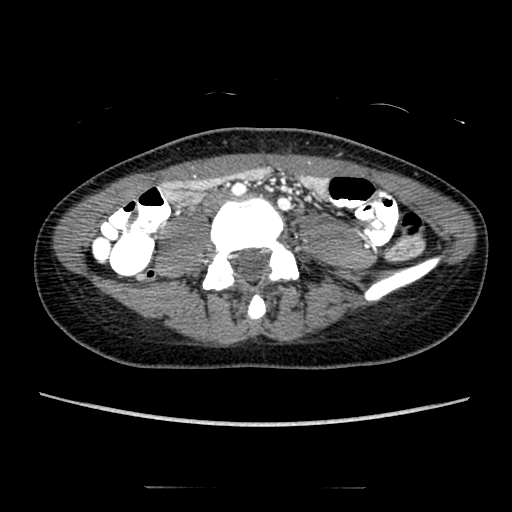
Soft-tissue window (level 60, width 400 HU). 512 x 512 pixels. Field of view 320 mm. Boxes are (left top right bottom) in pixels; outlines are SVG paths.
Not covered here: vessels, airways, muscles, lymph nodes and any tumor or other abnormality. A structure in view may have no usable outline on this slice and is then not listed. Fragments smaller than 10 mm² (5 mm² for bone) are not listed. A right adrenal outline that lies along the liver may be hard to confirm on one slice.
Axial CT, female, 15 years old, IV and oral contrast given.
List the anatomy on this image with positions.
| Structure | Location |
|---|---|
| Large bowel | outline M153 185L161 190L171 213L155 231L156 277L151 281H141L120 274L105 262L98 260L91 246L100 226L113 212Z; (383 210 427 261) |
| Small bowel | outline M265 164L272 165L276 169L270 176L258 181L240 180L226 182L210 192L199 203L186 209H177L172 204L160 184V182L198 180L226 176L250 170Z; outline M327 176L368 178L394 196L398 208L397 220L392 235L385 243L375 244L353 218L349 209L336 207L323 200L306 188L301 181L302 177Z |
| Bone | outline M252 198L266 201L280 219L283 226L276 240L292 254L297 276L272 279L271 250L266 247H245L232 251L227 259L232 269L233 282L221 289H205L204 279L217 252L210 236L214 218L225 203Z; (248 295 265 318); outline M432 259H435L437 261L436 263L426 273L418 278L401 285L376 299H368L366 297L367 291L376 283L398 272Z |
| Body surface (skin) | outline M237 126L303 128L348 138L410 162L464 194L481 214L488 238L483 284L466 319L443 341L412 357L382 365L338 369L230 367L165 370L131 367L100 357L71 339L49 316L36 288L35 245L49 213L71 191L110 166L184 136Z |